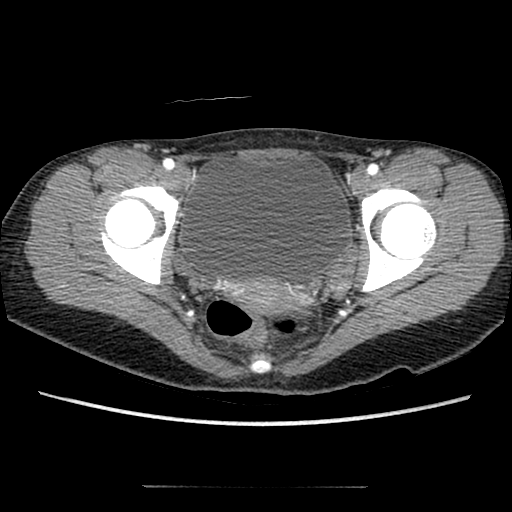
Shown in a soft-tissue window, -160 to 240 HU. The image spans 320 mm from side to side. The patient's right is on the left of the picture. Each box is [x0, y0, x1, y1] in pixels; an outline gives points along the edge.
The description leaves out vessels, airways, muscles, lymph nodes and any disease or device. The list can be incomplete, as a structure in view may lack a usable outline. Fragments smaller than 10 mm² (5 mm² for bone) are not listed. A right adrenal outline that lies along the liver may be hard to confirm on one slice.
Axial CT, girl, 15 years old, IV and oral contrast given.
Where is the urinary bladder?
Outline 223,156 255,160 314,157 330,168 348,202 352,245 333,260 314,285 297,287 270,275 255,275 229,283 206,279 187,267 178,244 184,204 201,167 209,160; about 73.5 cm² on this slice.
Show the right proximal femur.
Outline 124,200 134,200 141,203 149,212 152,221 152,230 149,236 135,246 125,246 118,243 111,237 107,229 106,222 108,212 113,206; about 6.7 cm² on this slice.
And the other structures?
- Rectum: outline 216,298 233,302 262,318 276,316 297,318 301,328 289,337 273,336 261,348 248,347 228,341 211,333 204,321 206,305; about 11.4 cm² on this slice
- Uterus and cervix: [173, 250, 189, 275]; outline 257,278 279,280 306,294 316,300 316,302 306,312 279,312 266,315 258,313 229,297 204,290 201,287 203,284 238,286 243,282; about 10.5 cm² on this slice
- Left proximal femur: outline 405,204 418,206 423,209 432,219 435,229 435,236 431,246 424,253 415,257 402,257 393,253 382,240 383,223 387,215 394,208; about 8.9 cm² on this slice
- Other bones: outline 140,186 159,186 177,202 175,220 161,255 160,275 157,283 144,281 125,270 106,252 102,242 102,235 106,232 118,244 125,247 135,247 146,240 150,241 161,237 165,233 166,223 164,213 161,210 142,198 135,200 125,199 122,196 125,190; [253, 360, 268, 371]; outline 383,189 406,190 417,197 418,203 416,205 405,203 395,207 390,205 378,210 369,224 371,238 381,248 385,246 399,257 415,258 420,256 422,261 415,269 404,276 366,291 363,286 368,272 370,252 362,221 362,201
- Outer skin contour: outline 245,128 302,128 360,138 415,140 452,148 482,162 498,179 510,213 510,297 499,324 470,352 428,371 398,371 371,383 332,393 288,396 177,389 76,353 24,329 11,319 1,297 1,219 25,184 43,166 69,152 105,142 187,138